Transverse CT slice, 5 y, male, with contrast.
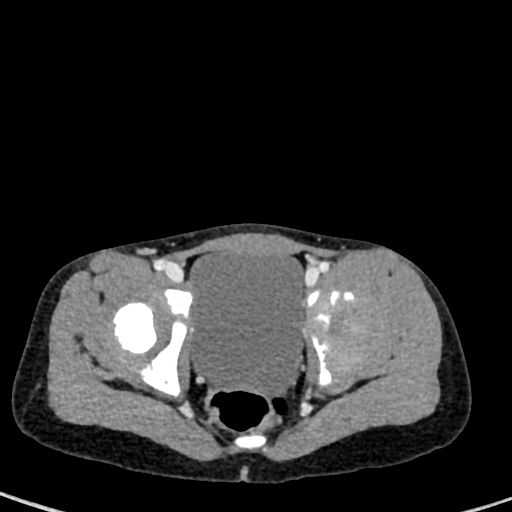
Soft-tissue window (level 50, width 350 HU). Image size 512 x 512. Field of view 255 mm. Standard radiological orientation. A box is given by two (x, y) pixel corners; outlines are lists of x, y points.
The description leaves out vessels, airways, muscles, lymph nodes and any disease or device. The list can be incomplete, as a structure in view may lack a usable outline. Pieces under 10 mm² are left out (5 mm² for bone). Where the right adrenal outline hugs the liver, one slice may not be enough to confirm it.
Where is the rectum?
Outline (212, 387) (255, 391) (268, 397) (283, 395) (289, 404) (289, 411) (280, 425) (263, 434) (256, 431) (244, 433) (228, 431) (214, 422) (204, 407) (206, 393); 7.7 cm².
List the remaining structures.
Urinary bladder: outline (214, 252) (281, 254) (293, 258) (301, 268) (302, 345) (299, 365) (294, 380) (281, 392) (269, 395) (256, 389) (213, 384) (194, 367) (191, 344) (198, 298) (191, 272) (197, 260); 35.4 cm²
Right femoral head: (114, 303)-(156, 352); 4.1 cm²
Left femoral head: (349, 321)-(362, 333)
Other bones: outline (175, 322) (180, 322) (186, 328) (185, 335) (177, 356) (176, 372) (179, 391) (176, 395) (167, 393) (150, 385) (143, 379) (144, 377) (141, 373) (142, 370) (148, 366) (152, 366) (152, 361) (170, 343) (172, 338) (172, 327); (165, 289)-(191, 316); (236, 436)-(264, 447); (308, 291)-(318, 305); (313, 338)-(331, 384); (318, 314)-(328, 322); (330, 291)-(338, 303); (344, 292)-(353, 299)
Skin surface: outline (241, 223) (273, 224) (372, 242) (401, 254) (420, 268) (436, 286) (449, 309) (469, 373) (470, 412) (457, 437) (434, 452) (392, 467) (257, 486) (189, 483) (136, 475) (109, 465) (56, 454) (22, 431) (12, 410) (14, 377) (38, 299) (60, 268) (80, 256) (113, 246)